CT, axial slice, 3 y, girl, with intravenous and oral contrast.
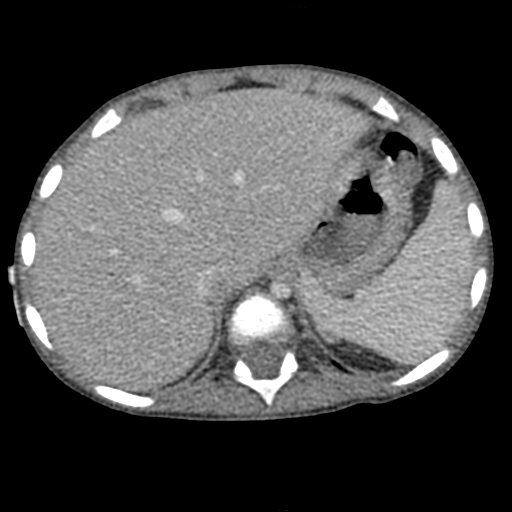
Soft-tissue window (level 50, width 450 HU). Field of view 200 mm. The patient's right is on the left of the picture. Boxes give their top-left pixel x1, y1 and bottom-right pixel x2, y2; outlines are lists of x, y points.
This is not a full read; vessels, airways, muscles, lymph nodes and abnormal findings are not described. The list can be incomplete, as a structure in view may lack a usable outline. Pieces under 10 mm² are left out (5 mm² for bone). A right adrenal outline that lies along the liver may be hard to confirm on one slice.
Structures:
Spinal canal at x1=247 y1=346 x2=280 y2=375. Liver at outline [250, 89, 286, 90, 321, 98, 359, 112, 367, 118, 369, 125, 356, 136, 337, 162, 311, 222, 257, 276, 218, 294, 213, 305, 209, 345, 194, 365, 174, 380, 146, 390, 125, 389, 95, 381, 59, 352, 38, 306, 32, 265, 44, 210, 75, 162, 95, 141, 111, 131, 152, 110, 181, 100, 221, 91]. Spleen at outline [440, 180, 450, 184, 461, 202, 471, 244, 463, 308, 449, 337, 422, 360, 410, 364, 380, 355, 316, 321, 309, 314, 312, 308, 362, 288, 396, 256, 425, 220]. The stomach is at outline [353, 157, 382, 162, 401, 181, 408, 203, 406, 233, 396, 250, 361, 282, 345, 289, 308, 284, 284, 268, 281, 257, 312, 226, 336, 171, 344, 161]. Large intestine: x1=371 y1=129 x2=423 y2=188. Left adrenal gland: x1=316 y1=325 x2=335 y2=343. Skeleton at x1=21 y1=233 x2=35 y2=265; x1=26 y1=306 x2=51 y2=347; x1=40 y1=165 x2=62 y2=197; x1=92 y1=109 x2=120 y2=136; x1=97 y1=386 x2=152 y2=406; x1=233 y1=296 x2=283 y2=336; outline [288, 353, 290, 353, 293, 356, 297, 366, 295, 370, 290, 373, 290, 376, 287, 380, 273, 393, 273, 396, 269, 403, 266, 401, 263, 395, 256, 389, 238, 380, 238, 376, 234, 371, 237, 363, 241, 361, 248, 368, 251, 377, 254, 380, 275, 380, 281, 373, 282, 363, 285, 356]; x1=373 y1=98 x2=397 y2=119; outline [443, 350, 447, 352, 447, 357, 434, 369, 411, 382, 403, 384, 395, 383, 422, 362]; x1=432 y1=138 x2=456 y2=172; x1=467 y1=204 x2=483 y2=235; x1=471 y1=269 x2=486 y2=305. Outer skin contour at outline [250, 64, 311, 64, 358, 74, 408, 100, 445, 133, 477, 185, 491, 232, 493, 277, 481, 322, 463, 354, 438, 379, 414, 393, 381, 403, 307, 417, 263, 421, 166, 419, 134, 415, 101, 405, 63, 383, 46, 366, 28, 340, 16, 314, 10, 285, 12, 256, 20, 221, 36, 179, 60, 144, 97, 108, 115, 96, 182, 72].